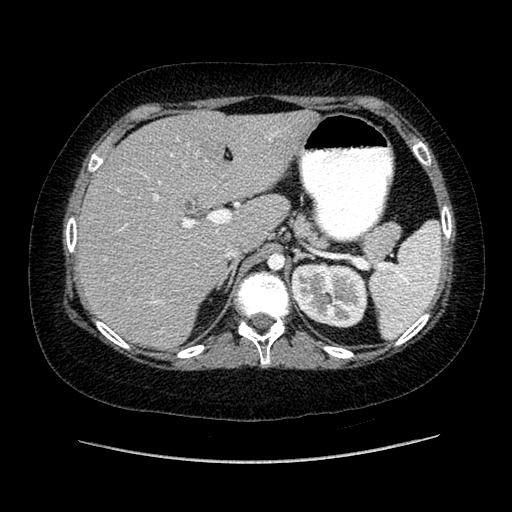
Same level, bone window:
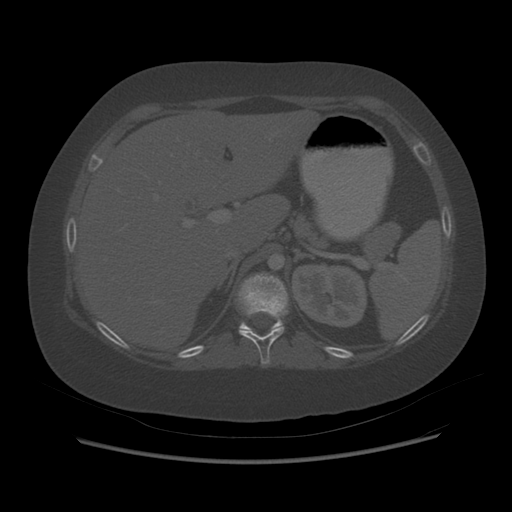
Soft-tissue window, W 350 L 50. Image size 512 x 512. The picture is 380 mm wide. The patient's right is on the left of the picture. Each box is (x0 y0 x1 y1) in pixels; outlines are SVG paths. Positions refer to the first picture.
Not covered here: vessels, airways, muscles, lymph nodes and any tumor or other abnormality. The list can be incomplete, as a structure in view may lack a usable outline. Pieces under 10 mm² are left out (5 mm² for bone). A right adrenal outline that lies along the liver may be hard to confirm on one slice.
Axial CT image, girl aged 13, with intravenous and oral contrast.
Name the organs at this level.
Liver, gallbladder, right adrenal gland, spinal canal, left kidney, left adrenal gland, pancreas, stomach and spleen.
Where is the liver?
Outline M304 109L314 110L318 117L303 134L278 176V184L288 202L285 218L256 245L228 261L200 302L187 338L178 345L158 348L134 343L115 332L96 314L87 297L78 257L84 196L107 158L127 137L166 118L196 112L255 115Z with a hole M187 198L195 206L193 214H187L183 209Z.
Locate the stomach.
Outline M335 114L354 116L372 124L388 140L393 156V175L379 220L363 236L350 241L327 237L318 228L313 216V200L304 189L300 174L299 156L307 135L319 121Z.
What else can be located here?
Gallbladder: (184 199 195 213)
Right adrenal gland: outline M243 257L237 264L228 292H225L232 275L231 269L228 272L221 287L219 290H217V286L228 268L236 260Z
Spinal canal: (252 313 271 329)
Left kidney: outline M302 265L344 266L359 275L366 292L365 306L359 319L350 325L338 326L317 321L309 316L297 303L293 293V275L295 270Z
Left adrenal gland: (293 249 315 264)
Pancreas: outline M297 212H301L315 230L330 243L328 247L324 249L319 248L297 237L294 231V221Z; (363 221 402 263)
Spleen: outline M429 219L438 221L441 236V263L433 295L417 319L396 339L386 340L380 333L376 306L369 290L370 278L376 270L394 268L398 264L397 253L402 243Z
Bones: (66 218 76 251); (90 154 102 170); outline M97 322H101L106 325L119 336L128 346L123 347L109 339L98 328Z; outline M197 345L203 346V349L199 353L185 358L178 356V354L182 350Z; outline M256 274L277 278L283 284L287 294V304L285 307L287 311L279 316L283 331L269 346V361L267 363H262L257 346L239 332V326L243 322L256 334L264 336L277 321L274 316L266 312L259 311L248 314L244 308V304L239 299L240 296L238 293L244 281Z; (324 346 352 358); outline M424 315H427V319L421 328L408 339L397 344L396 343L400 337L419 318Z; outline M420 142L429 152V163L427 165H425L419 159L413 149V147Z; (442 207 451 237)
Skin surface: outline M186 62H330L360 66L398 81L435 118L457 150L471 180L485 254V283L475 324L459 352L436 376L405 395L360 409L273 421H226L115 407L74 389L52 369L36 336L28 290L30 231L42 185L66 141L107 92L144 70Z